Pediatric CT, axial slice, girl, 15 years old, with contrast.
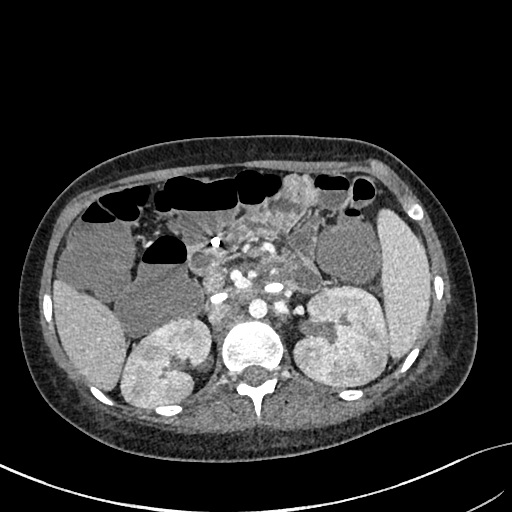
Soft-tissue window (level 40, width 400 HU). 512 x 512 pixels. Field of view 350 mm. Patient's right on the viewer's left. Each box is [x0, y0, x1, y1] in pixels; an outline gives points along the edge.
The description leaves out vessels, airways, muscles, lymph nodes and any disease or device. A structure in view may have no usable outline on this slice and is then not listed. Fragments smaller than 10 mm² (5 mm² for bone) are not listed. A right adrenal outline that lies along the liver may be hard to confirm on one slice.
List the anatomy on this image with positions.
[{"structure": "spinal canal", "location": ["[237, 365, 271, 385]"]},
{"structure": "liver", "location": ["outline 55,280 93,296 116,317 125,339 126,354 118,380 112,389 104,390 94,385 68,356 55,320"], "area": "24.4 cm²"},
{"structure": "spleen", "location": ["outline 385,208 394,212 419,240 429,270 429,301 423,325 412,346 398,358 390,350 382,285 383,254 377,214"], "area": "25.6 cm²"},
{"structure": "duodenum", "location": ["outline 262,278 274,278 285,285 285,289 280,297 277,299 269,299 258,296 254,297 245,304 224,302 217,304 209,310 206,309 206,296 215,292 219,292 227,287 232,287 238,290 245,290"], "area": "6.1 cm²"},
{"structure": "small intestine", "location": ["outline 292,172 338,172 350,179 367,175 377,186 377,197 372,204 338,211 311,206 289,230 291,232 315,213 322,214 314,251 314,261 322,277 319,288 307,294 298,293 279,278 255,269 258,259 249,257 247,251 256,246 270,256 276,255 284,238 281,233 275,240 257,235 247,238 223,261 227,271 223,287 206,293 203,278 189,269 190,247 218,234 249,210 272,198 281,189 284,176"], "area": "48.8 cm²"},
{"structure": "large intestine", "location": ["outline 243,168 276,174 281,178 281,184 268,199 238,213 222,230 189,247 187,269 203,293 203,310 199,315 166,321 133,338 125,334 111,301 103,302 91,291 77,289 57,277 58,260 69,229 79,214 100,195 177,175 226,177", "outline 351,208 363,211 370,219 381,251 381,271 368,285 357,285 331,275 323,271 316,262 320,232 331,225 337,215"], "area": "112.2 cm²"},
{"structure": "right kidney", "location": ["outline 181,318 200,320 211,337 209,351 200,365 193,365 186,356 176,354 168,356 163,366 164,371 180,370 188,374 193,380 190,393 175,403 152,408 129,403 120,389 129,356 137,344 153,330"], "area": "25.2 cm²"},
{"structure": "left kidney", "location": ["outline 340,286 360,288 378,301 388,340 383,370 365,383 347,387 327,385 312,379 300,369 293,357 295,345 303,338 323,336 331,344 335,342 334,323 314,317 307,310 307,304 320,291"], "area": "32.9 cm²"},
{"structure": "bones", "location": ["[43, 295, 51, 321]", "[91, 387, 111, 404]", "[156, 405, 181, 415]", "[222, 321, 282, 372]", "outline 273,379 275,379 276,381 273,391 263,395 258,415 256,413 253,400 246,394 242,395 238,393 237,387 241,383 244,383 252,387 257,387 264,382", "[340, 390, 362, 400]", "[401, 348, 418, 371]", "[408, 204, 422, 219]", "[434, 276, 443, 299]"]},
{"structure": "skin surface", "location": ["outline 263,134 348,138 374,144 398,158 431,191 457,232 475,291 477,343 465,380 446,401 424,413 334,447 290,457 223,463 171,461 120,451 92,438 49,405 37,388 24,356 18,321 18,294 26,254 38,225 67,186 110,158 174,140"]}]